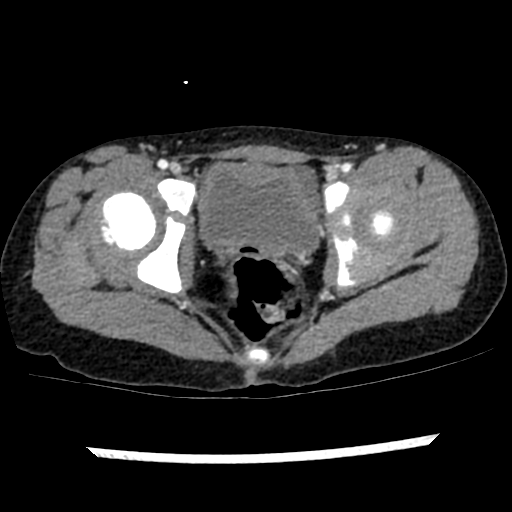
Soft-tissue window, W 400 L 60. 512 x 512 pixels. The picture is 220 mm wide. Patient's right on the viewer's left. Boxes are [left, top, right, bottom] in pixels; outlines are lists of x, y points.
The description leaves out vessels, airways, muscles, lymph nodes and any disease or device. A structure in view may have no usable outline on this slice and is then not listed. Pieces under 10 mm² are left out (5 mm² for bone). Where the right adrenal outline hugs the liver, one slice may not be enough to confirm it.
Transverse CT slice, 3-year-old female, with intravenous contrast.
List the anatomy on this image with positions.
| Label | Position |
|---|---|
| Urinary bladder | outline 218,163 310,168 315,173 318,192 316,247 310,253 302,254 272,252 256,244 206,240 200,232 201,187 208,168 |
| Rectum | outline 240,255 278,260 299,282 305,297 306,309 300,319 256,344 244,340 223,317 232,293 230,265 |
| Uterus and cervix | [230, 246, 266, 254] |
| Right femoral head | [102, 193, 155, 249] |
| Left femoral head | [374, 210, 393, 233] |
| Other bones | outline 168,217 185,226 177,249 176,263 181,286 177,292 169,292 160,289 141,280 137,275 139,263 163,241 166,232 166,220; [157, 179, 195, 215]; [249, 349, 267, 361]; [325, 182, 348, 212]; outline 334,237 342,241 351,238 357,246 357,248 352,253 353,256 351,262 345,263 345,266 349,273 349,279 354,282 350,285 338,284 337,279 339,270 339,258 335,246 |
| Outer skin contour | outline 232,125 278,126 398,138 424,146 460,167 484,195 510,264 509,284 486,322 462,344 422,359 352,373 308,386 263,386 225,392 99,381 69,371 21,346 1,303 4,299 0,272 1,241 38,184 64,161 111,140 |